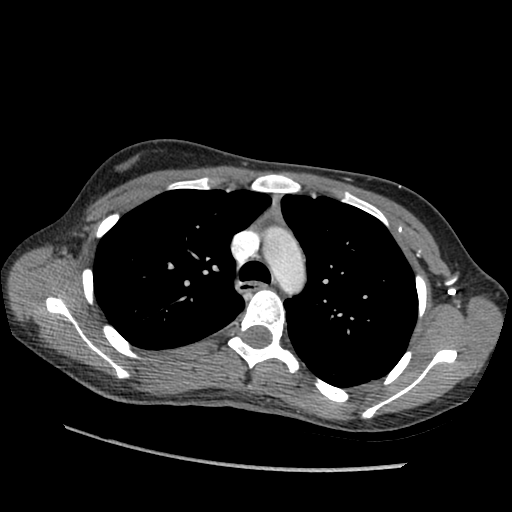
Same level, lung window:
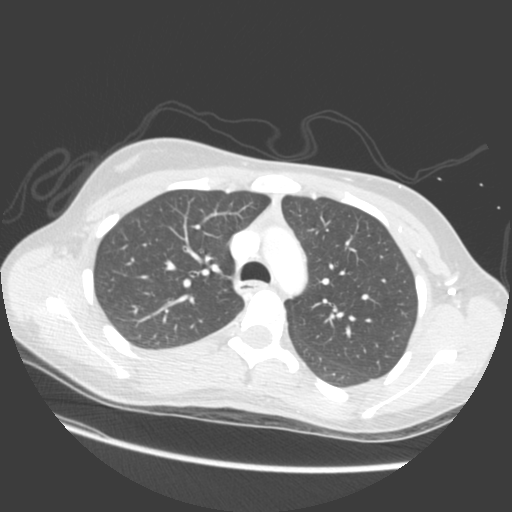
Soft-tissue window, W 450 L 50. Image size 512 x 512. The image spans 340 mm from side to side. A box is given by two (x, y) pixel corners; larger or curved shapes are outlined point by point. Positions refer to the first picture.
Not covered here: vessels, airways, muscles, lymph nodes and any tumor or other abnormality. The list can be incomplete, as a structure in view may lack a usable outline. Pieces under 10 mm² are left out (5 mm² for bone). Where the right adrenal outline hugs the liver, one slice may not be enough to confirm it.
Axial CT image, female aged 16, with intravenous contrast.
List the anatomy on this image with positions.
- Right breast: outline (160, 139) (180, 140) (207, 146) (229, 154) (232, 159) (225, 165) (155, 169) (114, 186) (96, 199) (88, 200) (81, 195) (82, 189) (92, 175) (111, 156) (134, 144)
- Right lung: outline (180, 189) (225, 192) (243, 189) (266, 194) (271, 201) (247, 227) (235, 233) (229, 243) (235, 262) (229, 277) (243, 299) (242, 310) (225, 326) (197, 341) (166, 349) (144, 349) (129, 342) (108, 321) (99, 306) (94, 293) (95, 252) (101, 238) (123, 215) (158, 194)
- Esophagus: (237, 282)-(260, 291)
- Spinal canal: (244, 325)-(271, 348)
- Thymus: outline (273, 202) (277, 202) (279, 204) (279, 210) (284, 221) (283, 224) (271, 219) (258, 220)
- Left lung: outline (288, 195) (306, 196) (312, 200) (324, 196) (377, 219) (411, 269) (417, 296) (415, 323) (402, 355) (379, 377) (344, 387) (333, 385) (319, 377) (294, 348) (288, 334) (284, 303) (304, 291) (308, 283) (308, 260) (282, 212) (282, 200) with a hole (334, 306) (344, 314) (330, 322) (328, 318) (334, 312)
- Bones: outline (49, 297) (60, 299) (67, 308) (83, 335) (91, 344) (116, 365) (124, 370) (128, 375) (124, 377) (119, 377) (115, 368) (106, 359) (88, 345) (80, 335) (75, 325) (66, 316) (60, 313) (50, 312) (46, 306) (46, 300); (82, 269)-(92, 303); outline (115, 214) (118, 216) (115, 223) (103, 234) (98, 236) (96, 233) (100, 224) (109, 216); outline (105, 326) (113, 328) (127, 342) (130, 351) (136, 356) (132, 357) (118, 351) (108, 341) (105, 336); (170, 178)-(208, 188); outline (262, 290) (273, 292) (281, 302) (284, 319) (278, 344) (296, 360) (298, 367) (293, 372) (289, 370) (285, 362) (276, 357) (257, 362) (250, 367) (246, 360) (228, 344) (234, 337) (238, 337) (254, 349) (262, 349) (272, 342) (272, 333) (264, 325) (256, 324) (244, 330) (241, 328) (242, 320) (251, 299) (256, 293); (252, 175)-(299, 192); outline (318, 380) (341, 389) (345, 392) (347, 398) (342, 402) (336, 402) (326, 397) (318, 389) (316, 385); outline (346, 192) (359, 200) (370, 204) (380, 211) (386, 219) (387, 224) (375, 215) (351, 203) (343, 201); outline (443, 349) (455, 350) (456, 357) (452, 362) (438, 362) (434, 364) (426, 372) (426, 374) (405, 393) (380, 406) (370, 417) (365, 417) (363, 415) (363, 413) (367, 409) (387, 400) (413, 383) (428, 366) (434, 356) (440, 350); outline (407, 352) (410, 353) (410, 358) (407, 365) (393, 381) (388, 384) (384, 383) (390, 372); (416, 276)-(426, 315)
- Skin surface: outline (156, 139) (185, 140) (257, 160) (375, 176) (404, 186) (426, 200) (449, 224) (472, 259) (501, 286) (507, 297) (497, 339) (469, 395) (452, 409) (411, 427) (384, 433) (346, 433) (281, 415) (233, 407) (131, 405) (112, 401) (81, 386) (25, 346) (12, 331) (1, 296) (2, 264) (25, 239) (60, 217) (108, 158) (133, 144)